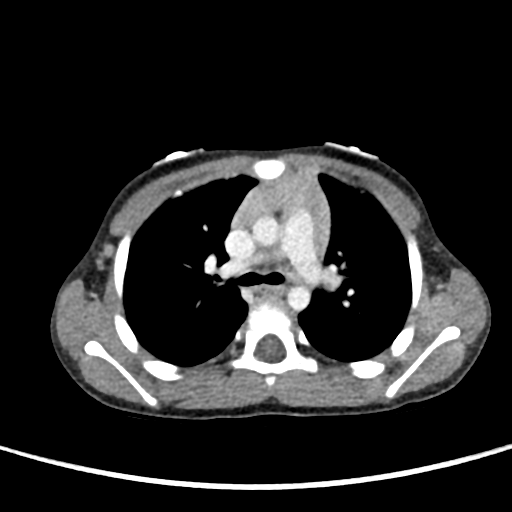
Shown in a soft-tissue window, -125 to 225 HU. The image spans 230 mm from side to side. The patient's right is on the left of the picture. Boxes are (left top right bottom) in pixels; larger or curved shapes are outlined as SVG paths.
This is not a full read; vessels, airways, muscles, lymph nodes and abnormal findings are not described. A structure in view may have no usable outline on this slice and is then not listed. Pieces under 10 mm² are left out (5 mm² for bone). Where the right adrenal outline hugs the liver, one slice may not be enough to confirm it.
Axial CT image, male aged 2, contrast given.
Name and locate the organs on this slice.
Spinal canal: (257 336 283 362). Right lung: outline M240 176L250 178L253 184L229 221L222 242L227 257L220 262L212 251L203 260L201 271L214 289L229 281L236 283L247 307L245 316L218 353L190 365L167 361L141 343L128 319L124 283L130 249L142 227L168 202L213 182Z. The left lung is at outline M325 176L371 198L396 229L407 256L410 295L403 323L389 344L363 359L344 360L324 353L312 344L300 324V315L311 306L317 294L328 298L341 295L339 302L347 309L356 293L351 286L344 288L350 278L346 273L349 261L344 252L341 249L335 251L340 260L337 263L328 260L333 217L321 182Z. Thymus: outline M289 174L310 176L317 183L325 198L329 213V233L322 254L318 249L314 218L303 207H278L261 213L245 226L234 227L232 225L240 206L254 188L264 182Z. Esophagus: (253 285 285 294). Skeleton: outline M89 341H96L155 400V403L153 405L148 403L128 379L112 363L98 355H90L87 353L84 347Z; outline M126 237L129 239V243L125 268L123 272L121 292L119 294L115 285L114 266L119 245Z; (115 315 137 352); (144 361 179 380); outline M265 304L282 312L289 320L288 329L293 336L295 348L303 358L311 359L316 363L314 371L294 368L281 373H261L253 369L235 367L233 365V362L240 359L244 354L246 333L250 329L249 320L251 313Z with a hole M268 332L275 333L282 340L286 348L287 356L279 363L268 364L257 361L252 355L256 342Z; (254 160 284 179); (351 360 383 378); outline M450 326H455L458 328L459 335L456 338L444 341L436 346L402 382L394 394L388 396L386 394L388 388L405 373L441 332L445 328Z; (392 327 413 356); (409 242 422 306). Outer skin contour: outline M328 143L368 152L399 172L420 196L442 241L483 288L490 312L487 336L477 358L455 385L430 399L373 415L160 421L116 410L92 397L75 382L62 365L52 342L54 302L63 282L89 246L108 207L130 180L156 161L184 150L275 149Z.